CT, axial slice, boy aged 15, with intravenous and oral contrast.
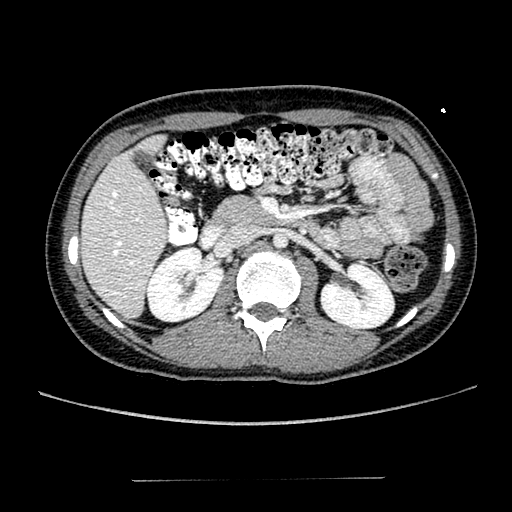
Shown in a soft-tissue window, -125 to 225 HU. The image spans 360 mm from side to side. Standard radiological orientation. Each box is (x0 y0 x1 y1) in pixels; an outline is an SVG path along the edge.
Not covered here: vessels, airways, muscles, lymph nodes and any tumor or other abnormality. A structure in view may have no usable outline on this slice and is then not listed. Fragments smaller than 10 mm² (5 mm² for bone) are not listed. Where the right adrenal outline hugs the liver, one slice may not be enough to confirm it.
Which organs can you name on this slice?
Liver, right kidney, large intestine, duodenum, pancreas, spinal canal, small intestine and left kidney.
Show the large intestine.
Outline M279 122L357 130L372 127L387 134L393 146L385 155L369 152L354 156L343 161L335 173L303 182L297 179L289 185L278 179L236 191L226 185L217 187L208 176L200 181L185 175L184 182L192 192L197 237L191 245L170 243L164 205L148 171L156 165L157 155L171 133L197 129L215 135L223 130L240 127L254 130Z; outline M397 245L413 246L422 250L428 257L427 265L418 280L417 287L411 293L403 294L396 292L390 284L388 276L384 270V260L388 251Z.
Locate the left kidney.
Outline M354 263L361 264L376 273L385 282L393 296L394 310L392 315L376 327L355 328L345 325L329 317L322 307L321 291L328 282H335L354 294L362 293V287L347 274V268Z.
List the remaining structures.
- Liver: outline M157 134L166 135V139L155 153L139 148L127 156L151 184L166 227L165 244L147 279L141 314L130 319L110 307L84 273L80 243L82 216L88 197L109 162Z
- Right kidney: outline M187 247L197 248L201 252L202 270L219 266L223 269V276L211 301L200 313L184 320L164 321L150 311L147 286L153 272L164 259Z
- Duodenum: outline M209 221L222 223L226 227V230L210 248L203 249L199 244V236L203 226Z
- Pancreas: outline M238 194L253 199L267 214L274 218L273 224L270 226H264L245 221L229 224L212 218L215 209L224 199L229 196Z
- Spinal canal: outline M261 302H268L275 306L278 311L277 315L266 321H262L255 317L251 309L254 305Z
- Small intestine: outline M264 185H279L290 187L291 190L287 193H257L256 191Z; outline M395 152L411 160L429 188L434 219L431 227L409 242L389 243L377 258L355 259L318 245L309 233L310 224L334 226L344 218L371 211L356 189L348 166L361 157H387Z; outline M340 173L344 178V182L340 186L335 188L321 189L314 187L308 183L331 178Z
- Skeleton: outline M74 236L77 238L78 245L77 259L75 263H72L68 255V246L70 240Z; (103 308 122 327); outline M262 252H271L276 256L287 258L291 261L300 277L299 292L295 299L285 308H279L268 301H259L251 306L244 307L238 295L237 277L240 268L248 258L255 253Z; outline M244 311L262 322H267L276 317L285 319L282 328L280 330L275 329L267 337L265 344L266 346L264 349L262 347L258 335L251 328L246 327L244 325V320L238 314L239 312Z; (397 308 416 325); outline M448 244H450L453 248L454 262L447 271L444 268V264L446 260V247Z
- Outer skin contour: outline M284 84L334 86L389 98L412 112L449 157L467 191L477 235L471 286L451 325L432 345L398 365L372 375L318 387H296L272 381H181L131 371L98 358L81 343L62 317L46 271V229L50 209L62 177L78 150L110 117L146 100L191 90Z